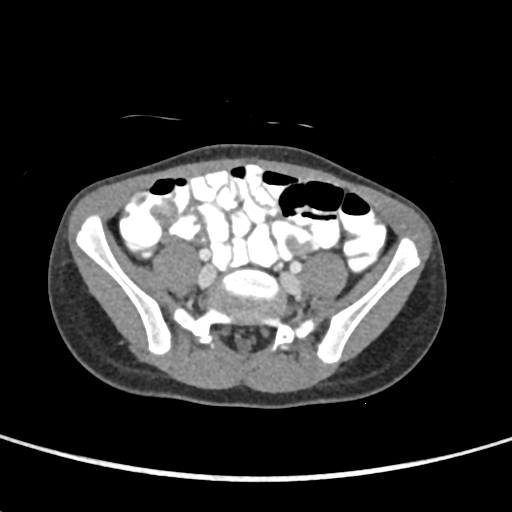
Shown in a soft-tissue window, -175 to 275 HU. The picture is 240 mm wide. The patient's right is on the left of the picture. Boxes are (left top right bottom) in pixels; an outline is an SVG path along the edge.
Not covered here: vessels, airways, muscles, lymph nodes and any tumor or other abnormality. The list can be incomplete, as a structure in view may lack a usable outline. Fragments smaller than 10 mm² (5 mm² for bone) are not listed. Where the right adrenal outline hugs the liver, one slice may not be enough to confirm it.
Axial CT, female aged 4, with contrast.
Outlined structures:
Large bowel at outline M178 176L187 179L191 201L207 243L195 245L184 240L169 241L161 244L149 259L140 260L126 247L119 232L118 224L124 206L133 194L145 189L156 178Z; outline M349 190L368 201L386 227V236L379 257L371 267L360 272H353L348 267L343 253V246L347 237L340 222L339 211Z. The small bowel is at outline M243 164H255L343 187V197L337 210L341 229L339 241L329 249L299 255L289 261L281 259L268 268L247 263L223 271L217 269L210 261L212 250L204 222L192 198L190 179Z. Bone at outline M91 216L99 218L105 240L122 271L158 305L170 334V347L164 353L157 354L149 349L146 329L129 296L118 282L78 245L77 235L84 222Z; outline M179 308L186 312L194 320H197L204 316L211 309H214L230 318V321L211 323L209 326L208 334L211 337L210 341L207 343L201 342L199 336L195 335L189 329L182 326L174 318V313Z; (223 269 278 299); outline M267 319H276L281 324L288 326L294 332L303 323L309 320L312 322L313 326L312 329L303 337H299L295 333L293 339L290 342L278 344L273 349L278 327L276 325L266 323L264 320Z; outline M404 238L413 243L419 263L400 277L368 310L347 338L339 358L331 363L323 361L318 356V347L329 329L332 317L364 296L378 282Z. Body surface (skin) at outline M215 144H271L309 151L399 194L425 214L437 234L442 251L445 307L431 345L402 378L377 393L346 402L287 408L224 407L122 391L95 377L72 355L58 331L48 295L50 253L62 216L72 199L84 188L105 178Z.